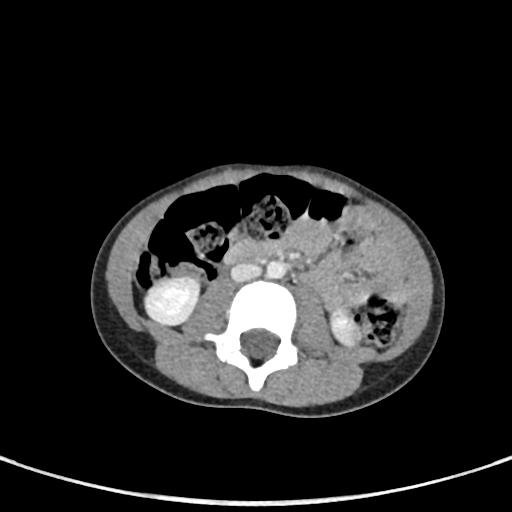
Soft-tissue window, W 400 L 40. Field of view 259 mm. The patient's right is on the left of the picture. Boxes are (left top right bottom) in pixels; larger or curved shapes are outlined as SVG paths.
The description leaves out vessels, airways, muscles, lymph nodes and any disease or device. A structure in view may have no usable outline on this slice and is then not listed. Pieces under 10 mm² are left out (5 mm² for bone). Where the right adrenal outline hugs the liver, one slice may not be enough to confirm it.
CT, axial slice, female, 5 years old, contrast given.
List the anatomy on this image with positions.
Large intestine: outline M262 171L299 176L315 188L303 215L275 240L252 236L237 240L224 256L219 275L207 285L192 275H171L144 291L137 288L133 280L137 254L160 214L176 196Z; (348 292 402 348); 36.1 cm²
Right kidney: (144 277 200 325); 5.5 cm²
Small intestine: outline M317 186L359 200L381 219L403 262L407 284L405 306L376 290L347 311L334 309L328 312L318 293L298 278V274L312 267L314 262L305 253L294 249L270 258L258 256L254 263H224L231 248L240 240L277 241L308 212Z; 28.0 cm²
Left kidney: (330 310 357 347); 1.9 cm²
Bones: outline M253 282H270L281 286L291 295L295 305V320L290 341L297 358L293 364L268 374L256 390L250 386L248 376L241 368L218 356L215 342L207 337L210 334H222L227 329L234 298L243 287Z with a hole M252 327L268 329L281 339L276 354L258 368L251 367L239 351L240 334Z
Skin surface: outline M230 162L267 166L313 165L338 172L382 195L418 225L441 267L444 310L439 335L430 355L406 384L387 397L350 412L326 417H294L256 409L210 407L182 401L136 377L109 352L96 328L90 296L94 263L106 236L127 211L151 193L205 168Z